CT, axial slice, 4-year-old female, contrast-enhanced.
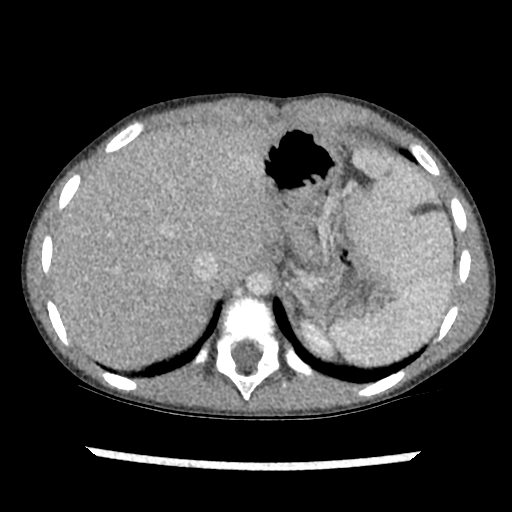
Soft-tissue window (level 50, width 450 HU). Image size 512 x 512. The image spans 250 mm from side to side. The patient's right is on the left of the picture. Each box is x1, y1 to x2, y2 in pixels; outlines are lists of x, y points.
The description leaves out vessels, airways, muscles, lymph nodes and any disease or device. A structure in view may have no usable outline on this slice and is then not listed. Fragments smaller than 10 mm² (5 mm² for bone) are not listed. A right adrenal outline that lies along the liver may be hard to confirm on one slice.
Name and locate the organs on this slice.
Spinal canal at outline [241, 340, 256, 342, 261, 347, 261, 358, 259, 362, 253, 367, 241, 367, 237, 365, 232, 359, 232, 346, 236, 342]. The right lung is at outline [200, 342, 195, 354, 184, 363, 160, 373, 153, 373, 151, 371, 151, 368, 159, 364, 168, 363, 185, 354]; x1=203 y1=312 x2=217 y2=338. Left lung: outline [275, 300, 278, 300, 281, 304, 287, 321, 297, 341, 309, 354, 320, 362, 334, 366, 345, 366, 359, 370, 372, 371, 376, 369, 388, 368, 405, 360, 411, 359, 402, 367, 383, 377, 361, 382, 342, 379, 320, 371, 306, 362, 296, 352, 293, 344, 280, 329, 274, 314]. Liver: outline [200, 121, 239, 121, 277, 126, 259, 151, 257, 175, 261, 193, 282, 238, 212, 299, 202, 330, 186, 347, 136, 369, 109, 367, 89, 356, 75, 343, 56, 304, 53, 251, 60, 224, 82, 183, 113, 153, 151, 130]. The spleen is at outline [356, 148, 388, 154, 429, 181, 440, 200, 422, 203, 414, 213, 417, 216, 443, 210, 454, 241, 451, 294, 435, 332, 415, 351, 376, 366, 356, 366, 349, 362, 328, 332, 338, 319, 373, 314, 394, 298, 390, 285, 355, 246, 346, 229, 346, 195, 360, 183, 369, 188, 374, 181, 352, 163, 351, 151]. Stomach at outline [290, 123, 312, 127, 336, 143, 345, 234, 352, 246, 382, 277, 392, 295, 383, 305, 362, 313, 341, 315, 326, 328, 311, 319, 304, 305, 286, 285, 286, 281, 298, 273, 298, 263, 266, 199, 261, 182, 262, 151, 276, 131]. Left kidney at outline [299, 316, 302, 316, 312, 322, 326, 335, 337, 353, 336, 359, 331, 360, 322, 357, 310, 348, 302, 335, 299, 324]. The bones are at x1=41 y1=236 x2=52 y2=272; x1=47 y1=301 x2=68 y2=344; x1=59 y1=175 x2=80 y2=208; x1=103 y1=373 x2=136 y2=390; outline [135, 123, 140, 124, 142, 128, 131, 141, 116, 150, 110, 152, 106, 151, 107, 145, 113, 138, 120, 132]; x1=196 y1=350 x2=206 y2=362; outline [244, 298, 256, 300, 267, 309, 272, 322, 270, 335, 277, 343, 278, 363, 278, 367, 254, 387, 247, 399, 244, 398, 235, 383, 216, 365, 218, 342, 226, 334, 224, 323, 228, 315, 227, 312, 237, 300] with a hole [245, 337, 256, 340, 263, 350, 257, 365, 258, 371, 246, 377, 235, 372, 235, 364, 230, 354, 231, 344]; x1=286 y1=350 x2=311 y2=375; outline [401, 371, 404, 373, 402, 378, 387, 389, 369, 396, 359, 394, 359, 392, 367, 386]; x1=412 y1=145 x2=439 y2=175; x1=438 y1=306 x2=457 y2=340; x1=451 y1=198 x2=466 y2=230; x1=459 y1=250 x2=470 y2=282. Skin surface at outline [212, 93, 267, 96, 332, 93, 351, 96, 393, 112, 433, 142, 459, 175, 477, 207, 489, 241, 495, 273, 494, 300, 487, 323, 458, 358, 388, 401, 343, 415, 281, 420, 195, 417, 131, 405, 100, 393, 62, 364, 38, 331, 22, 288, 24, 243, 38, 205, 70, 160, 121, 119, 152, 104].